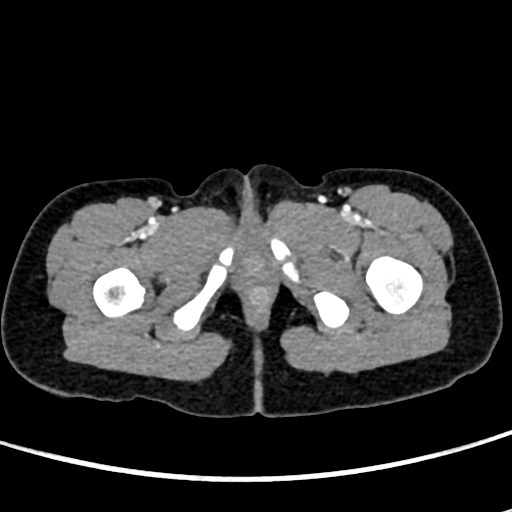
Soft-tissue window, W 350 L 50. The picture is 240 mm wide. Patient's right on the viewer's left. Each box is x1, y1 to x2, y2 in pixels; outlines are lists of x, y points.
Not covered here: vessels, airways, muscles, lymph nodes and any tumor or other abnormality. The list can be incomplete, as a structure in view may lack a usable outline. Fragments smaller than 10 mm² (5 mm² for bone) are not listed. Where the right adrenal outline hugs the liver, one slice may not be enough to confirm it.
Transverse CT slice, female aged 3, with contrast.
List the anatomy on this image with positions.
[{"structure": "rectum", "location": ["x1=249 y1=286 x2=270 y2=305"]},
{"structure": "upper right femur", "location": ["x1=92 y1=267 x2=145 y2=317"]},
{"structure": "upper left femur", "location": ["outline [379, 255, 387, 255, 407, 262, 422, 278, 423, 288, 421, 295, 415, 304, 402, 314, 391, 314, 385, 311, 378, 304, 365, 282, 364, 277, 368, 266]"]},
{"structure": "remaining bones", "location": ["outline [215, 265, 221, 266, 225, 269, 226, 273, 223, 281, 207, 301, 194, 326, 186, 330, 178, 327, 174, 322, 174, 314, 191, 301, 204, 288, 210, 272]", "x1=219 y1=248 x2=232 y2=265", "x1=271 y1=239 x2=289 y2=259", "x1=283 y1=263 x2=297 y2=280", "x1=314 y1=291 x2=348 y2=327"]},
{"structure": "body surface (skin)", "location": ["outline [258, 165, 276, 166, 308, 181, 344, 168, 400, 169, 423, 175, 446, 189, 477, 229, 499, 288, 502, 326, 486, 362, 437, 395, 393, 407, 341, 411, 304, 420, 243, 417, 213, 421, 149, 401, 104, 402, 52, 395, 27, 382, 1, 354, 1, 291, 29, 227, 57, 195, 87, 182, 134, 177, 158, 178, 178, 188, 188, 189, 220, 170]"]}]